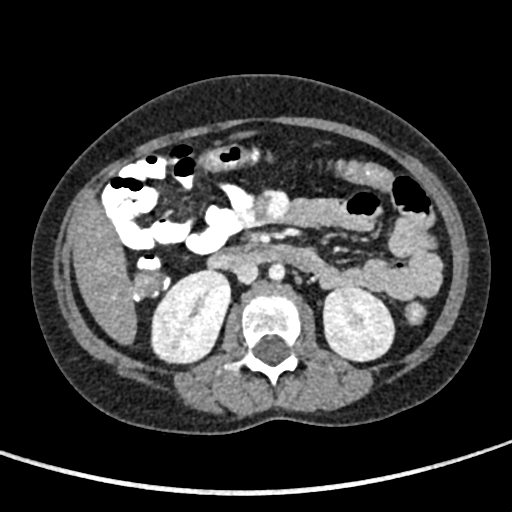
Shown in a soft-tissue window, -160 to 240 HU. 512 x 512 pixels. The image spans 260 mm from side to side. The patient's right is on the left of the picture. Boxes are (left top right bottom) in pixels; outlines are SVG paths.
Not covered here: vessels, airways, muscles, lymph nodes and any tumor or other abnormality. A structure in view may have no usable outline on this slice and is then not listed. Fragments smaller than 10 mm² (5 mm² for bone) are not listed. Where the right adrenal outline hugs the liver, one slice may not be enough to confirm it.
Transverse CT slice, 5-year-old female, with contrast.
On this slice:
| Label | Position |
|---|---|
| Spinal canal | (257 335 287 365) |
| Liver | outline M89 196L101 205L121 242L136 320L135 338L130 344L118 343L96 321L76 279L72 247Z; (228 130 257 139) |
| Duodenum | outline M244 244H279L296 247L312 246L327 263V266L320 276L313 272L303 271L284 261L257 263L250 260L240 264L234 270L207 267L206 260L218 250Z |
| Small intestine | outline M178 142L193 147L195 173L191 189L172 175L170 163L165 166L163 179L148 177L145 184L157 190V201L152 209L134 220L140 228L148 227L171 208L173 213L169 219L172 222L184 223L193 217L195 220L189 232L203 231L208 226L204 214L210 204L221 210L233 207L218 185L219 181L231 182L252 195L280 190L290 200L301 197L344 198L359 189H368L381 196L384 211L371 231L264 223L239 230L219 248L206 254L190 250L183 242L160 243L154 240L149 248L129 247L122 241L102 204V191L108 180L124 166L147 152L165 154Z; outline M399 174H408L418 180L432 199L436 220L429 230L438 241L435 252L442 262L441 287L433 296L419 295L408 301L395 299L385 291L360 286L324 289L320 279L329 266L344 271L357 266L362 268L373 258L384 261L394 258L388 243L400 213L392 203L391 187Z |
| Large intestine | (130 252 171 301); (197 142 275 173); outline M317 158L327 160L343 158L379 164L388 169L394 175L389 187V192L386 193L369 185L353 183L334 175L306 169L307 163Z; (404 300 425 326) |
| Right kidney | outline M206 270L223 275L230 287L227 310L211 350L191 363L161 359L151 345V322L156 307L177 282L190 274Z |
| Left kidney | outline M339 288L364 290L376 297L388 310L393 320L394 334L390 346L380 356L365 361H355L338 354L329 345L324 330L325 300Z |
| Skeleton | outline M250 352L257 359L271 367H275L292 355L296 359V364L293 369H286L282 371L278 375L275 382H272L270 378L263 372L255 371L245 363H241L236 371L224 368L225 364L240 362Z; (242 296 299 347) |
| Outer skin contour | outline M236 74L299 76L338 86L376 102L427 137L452 163L473 194L485 224L490 254L489 293L484 318L475 343L460 369L444 387L418 405L383 421L359 427L271 421L216 437L167 435L131 427L96 408L71 385L52 357L34 308L30 261L36 226L54 188L89 145L137 107L192 82Z |